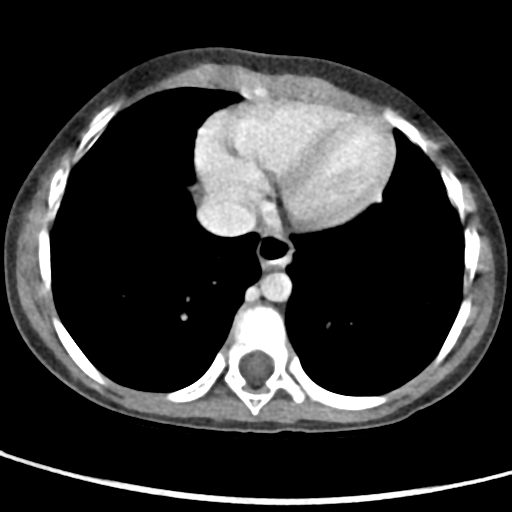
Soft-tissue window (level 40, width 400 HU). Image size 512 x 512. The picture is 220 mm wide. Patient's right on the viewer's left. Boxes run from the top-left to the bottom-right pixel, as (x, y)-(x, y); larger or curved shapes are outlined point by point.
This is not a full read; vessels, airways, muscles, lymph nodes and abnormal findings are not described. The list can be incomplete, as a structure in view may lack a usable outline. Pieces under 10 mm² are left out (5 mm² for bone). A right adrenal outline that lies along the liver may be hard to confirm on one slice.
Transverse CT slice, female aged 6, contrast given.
Anatomy:
| Structure | Location |
|---|---|
| Right lung | outline (180, 88) (218, 90) (236, 95) (235, 99) (214, 109) (192, 128) (195, 133) (191, 151) (192, 176) (189, 182) (178, 186) (191, 201) (194, 220) (209, 234) (219, 238) (237, 238) (247, 234) (257, 236) (253, 254) (259, 274) (243, 291) (243, 299) (233, 314) (227, 334) (208, 367) (188, 385) (171, 391) (153, 391) (124, 385) (109, 377) (89, 359) (66, 328) (54, 299) (52, 232) (74, 171) (108, 127) (147, 98) |
| Heart | outline (269, 100) (338, 108) (369, 117) (383, 125) (393, 140) (395, 151) (390, 171) (376, 196) (346, 220) (311, 230) (257, 227) (216, 204) (204, 189) (196, 166) (196, 141) (200, 129) (211, 116) (226, 108) |
| Spinal canal | (240, 352)-(272, 382) |
| Esophagus | (257, 234)-(292, 266) |
| Left lung | outline (397, 131) (435, 171) (457, 219) (463, 246) (459, 303) (445, 338) (422, 369) (382, 393) (348, 395) (323, 387) (302, 366) (286, 325) (288, 305) (294, 293) (294, 281) (288, 268) (298, 250) (294, 242) (297, 236) (345, 226) (384, 201) (384, 192) (398, 158) with a hole (327, 319) (332, 321) (330, 330) (338, 331) (329, 339) (323, 327) |
| Bones | (39, 230)-(49, 288); (48, 170)-(67, 207); outline (54, 320) (59, 322) (65, 329) (84, 356) (98, 373) (103, 381) (102, 383) (89, 376) (74, 361) (58, 335) (54, 325); outline (107, 108) (109, 108) (109, 110) (113, 112) (110, 118) (80, 147) (83, 137) (91, 128) (94, 119); outline (218, 354) (221, 354) (223, 357) (224, 365) (209, 388) (203, 394) (188, 401) (173, 401) (168, 397) (170, 394) (193, 384) (201, 378) (210, 368); outline (257, 307) (270, 308) (279, 316) (287, 351) (284, 370) (303, 394) (303, 399) (297, 402) (285, 388) (278, 387) (254, 414) (225, 380) (225, 377) (229, 371) (229, 353) (237, 342) (237, 326) (241, 315) with a hole (252, 349) (261, 349) (274, 359) (274, 372) (266, 382) (271, 390) (268, 394) (251, 394) (241, 389) (245, 382) (238, 371) (238, 360); outline (294, 357) (298, 359) (304, 373) (316, 385) (329, 392) (343, 396) (381, 397) (385, 399) (383, 402) (377, 405) (357, 410) (336, 408) (313, 399) (290, 370) (290, 365); outline (387, 113) (411, 125) (426, 143) (425, 149) (417, 142) (411, 139) (400, 128) (392, 124) (386, 118); outline (464, 302) (469, 303) (470, 310) (468, 316) (455, 342) (444, 356) (438, 361) (438, 356); (442, 172)-(466, 214); (465, 230)-(480, 277) |
| Skin surface | outline (206, 46) (321, 58) (366, 72) (396, 87) (419, 104) (467, 157) (493, 202) (510, 245) (510, 292) (481, 360) (468, 377) (446, 396) (404, 419) (366, 429) (325, 433) (212, 431) (157, 423) (103, 407) (61, 381) (30, 350) (14, 322) (1, 288) (1, 230) (26, 176) (64, 124) (114, 78) (155, 56) |